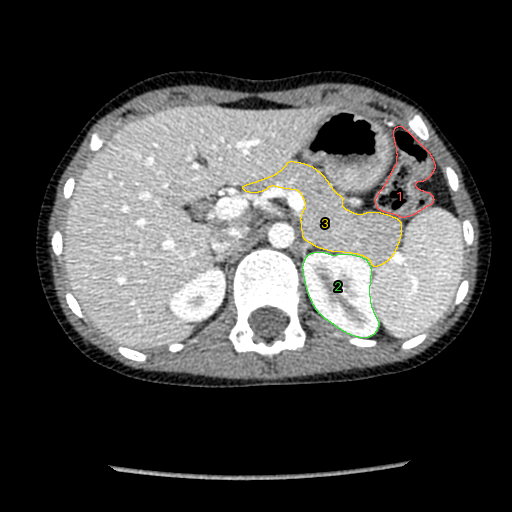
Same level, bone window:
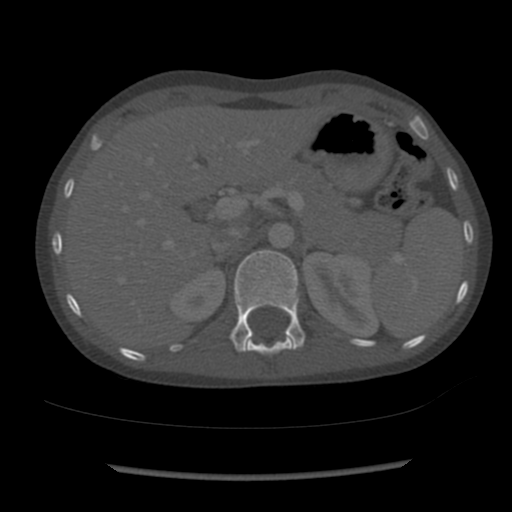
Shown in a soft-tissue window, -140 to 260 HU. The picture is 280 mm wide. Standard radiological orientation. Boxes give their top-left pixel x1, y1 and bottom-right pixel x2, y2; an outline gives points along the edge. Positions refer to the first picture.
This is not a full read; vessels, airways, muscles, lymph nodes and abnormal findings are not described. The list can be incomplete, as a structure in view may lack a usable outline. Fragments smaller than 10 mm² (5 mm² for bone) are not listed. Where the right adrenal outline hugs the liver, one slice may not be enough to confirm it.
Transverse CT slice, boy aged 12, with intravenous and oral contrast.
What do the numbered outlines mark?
1: large intestine
2: left kidney
3: pancreas
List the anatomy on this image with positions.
- Liver: outline [193, 106, 234, 110, 332, 108, 316, 122, 302, 145, 275, 170, 244, 183, 223, 185, 213, 193, 182, 205, 193, 222, 223, 228, 227, 238, 210, 244, 211, 265, 176, 288, 167, 300, 169, 313, 192, 326, 189, 335, 160, 347, 129, 347, 105, 334, 72, 290, 65, 261, 70, 204, 84, 172, 115, 134, 154, 114]; 100.2 cm²
- Right kidney: x1=168 y1=268 x2=225 y2=321; 6.2 cm²
- Right adrenal gland: x1=216 y1=256 x2=229 y2=272
- Pancreas: outline [289, 161, 307, 164, 319, 171, 342, 197, 342, 205, 346, 209, 357, 214, 380, 212, 397, 218, 401, 222, 401, 234, 392, 256, 384, 263, 373, 266, 362, 255, 317, 247, 302, 236, 300, 218, 305, 203, 297, 190, 273, 185, 258, 192, 242, 188, 275, 174]; 19.5 cm²
- Spinal canal: x1=249 y1=307 x2=286 y2=335
- Stomach: outline [339, 110, 355, 112, 379, 123, 387, 131, 392, 143, 392, 157, 381, 181, 362, 193, 349, 193, 336, 187, 318, 162, 306, 161, 302, 156, 316, 127, 328, 115]; 16.0 cm²
- Left kidney: outline [313, 252, 352, 254, 367, 260, 371, 268, 370, 302, 379, 322, 374, 334, 358, 337, 346, 333, 315, 309, 306, 289, 302, 269, 305, 257]; 14.4 cm²
- Small intestine: x1=346 y1=197 x2=363 y2=208
- Spleen: outline [436, 207, 451, 214, 461, 227, 463, 261, 459, 284, 451, 302, 432, 325, 409, 337, 398, 338, 390, 334, 378, 317, 372, 300, 372, 280, 377, 270, 402, 260, 404, 232, 408, 223, 421, 212]; 24.4 cm²
- Large intestine: outline [397, 126, 406, 129, 430, 153, 435, 164, 431, 175, 415, 184, 419, 189, 429, 192, 433, 196, 433, 202, 405, 217, 382, 211, 375, 204, 377, 194, 396, 163, 397, 154, 393, 130]; 9.9 cm²
- Bones: x1=52 y1=232 x2=62 y2=254; x1=64 y1=178 x2=74 y2=198; x1=66 y1=293 x2=82 y2=317; x1=90 y1=134 x2=102 y2=150; x1=119 y1=347 x2=145 y2=361; x1=169 y1=343 x2=182 y2=351; outline [264, 249, 287, 256, 295, 267, 299, 295, 297, 317, 305, 336, 303, 345, 271, 354, 238, 351, 229, 337, 237, 322, 233, 288, 236, 270, 246, 256] with a hole [266, 304, 276, 306, 290, 316, 290, 323, 284, 331, 285, 339, 278, 340, 271, 346, 261, 342, 255, 344, 251, 339, 253, 332, 247, 322, 252, 310]; x1=350 y1=337 x2=375 y2=347; x1=402 y1=334 x2=425 y2=349; x1=409 y1=115 x2=428 y2=139; x1=446 y1=167 x2=458 y2=190; x1=455 y1=280 x2=468 y2=303; x1=463 y1=220 x2=473 y2=244
- Skin surface: outline [182, 70, 260, 80, 318, 71, 349, 72, 397, 90, 427, 112, 471, 173, 485, 206, 491, 232, 489, 267, 479, 301, 466, 325, 443, 350, 411, 369, 355, 381, 186, 387, 121, 375, 94, 362, 73, 344, 50, 309, 38, 273, 36, 231, 46, 188, 80, 130, 109, 100, 141, 80]